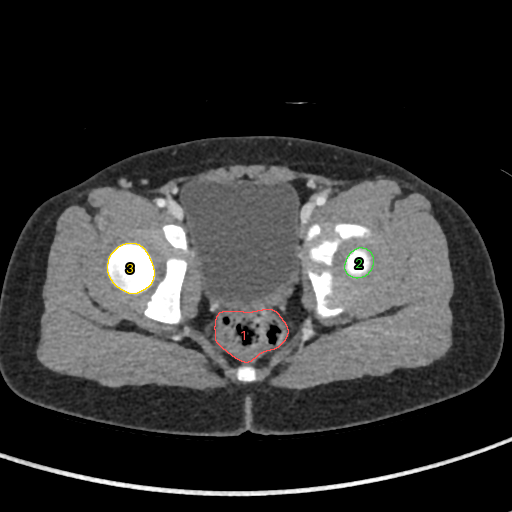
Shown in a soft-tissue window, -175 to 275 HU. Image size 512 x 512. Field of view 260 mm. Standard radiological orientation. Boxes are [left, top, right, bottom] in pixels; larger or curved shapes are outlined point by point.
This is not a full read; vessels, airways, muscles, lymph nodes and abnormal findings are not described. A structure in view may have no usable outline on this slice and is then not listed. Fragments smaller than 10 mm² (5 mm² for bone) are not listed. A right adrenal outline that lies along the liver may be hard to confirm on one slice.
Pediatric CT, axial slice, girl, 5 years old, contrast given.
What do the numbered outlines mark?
1: rectum
2: left femoral head
3: right femoral head
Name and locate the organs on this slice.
| Structure | Location |
|---|---|
| Urinary bladder | outline 199,176 239,181 282,180 294,188 299,206 298,268 291,284 273,302 256,308 233,308 213,301 206,294 180,201 184,182 |
| Rectum | outline 262,309 276,311 287,326 287,336 278,347 264,351 251,361 244,362 232,356 216,342 214,326 219,312 251,312 |
| Right femoral head | [107, 243, 154, 293] |
| Left femoral head | [344, 247, 373, 278] |
| Other bones | [146, 259, 185, 323]; [164, 225, 185, 248]; [238, 368, 254, 379]; [309, 226, 318, 236]; outline 323,273 327,273 331,279 331,288 326,296 325,302 329,308 337,310 337,312 332,315 323,315 318,310 316,294 310,277 312,274; [311, 242, 336, 263]; [337, 224, 364, 238] |
| Skin surface | outline 227,136 295,137 364,152 404,168 453,199 472,220 485,244 503,306 503,344 490,374 473,389 451,399 357,427 305,435 231,437 162,435 97,423 35,405 3,383 0,374 1,275 22,229 36,209 53,196 135,154 181,142 |